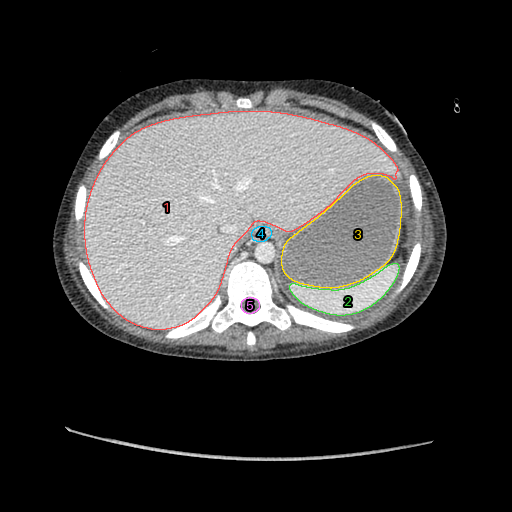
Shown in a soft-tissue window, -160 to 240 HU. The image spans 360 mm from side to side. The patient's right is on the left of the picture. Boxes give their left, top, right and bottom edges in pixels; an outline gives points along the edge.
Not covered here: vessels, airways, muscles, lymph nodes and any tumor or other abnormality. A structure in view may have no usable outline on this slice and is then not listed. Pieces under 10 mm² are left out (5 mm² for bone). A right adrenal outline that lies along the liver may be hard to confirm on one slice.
Axial CT, 12-year-old boy.
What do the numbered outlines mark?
1: liver
2: spleen
3: stomach
4: esophagus
5: spinal canal
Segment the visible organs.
Spinal canal at left=241, top=297, right=259, bottom=313. The esophagus is at left=251, top=226, right=271, bottom=241. The liver is at outline (228, 111) (287, 113) (346, 128) (379, 146) (397, 166) (396, 178) (382, 173) (358, 177) (323, 211) (292, 231) (255, 221) (232, 247) (216, 294) (194, 318) (166, 329) (136, 325) (123, 318) (106, 301) (88, 263) (84, 220) (94, 181) (112, 152) (141, 128) (173, 118). The spleen is at outline (392, 263) (397, 263) (399, 266) (397, 276) (392, 285) (375, 303) (356, 313) (336, 315) (318, 311) (301, 303) (289, 289) (291, 283) (319, 289) (337, 290) (348, 288) (362, 282). Stomach at outline (371, 175) (387, 177) (400, 195) (399, 235) (390, 259) (363, 279) (339, 287) (313, 286) (289, 278) (281, 265) (286, 241) (353, 184). The bones are at left=75, top=187, right=85, bottom=217; outline (81, 264) (84, 265) (91, 274) (105, 305) (101, 304) (95, 298) (85, 284) (80, 272); outline (115, 133) (117, 133) (118, 136) (114, 146) (105, 156) (101, 157) (100, 151) (102, 147); outline (243, 262) (252, 262) (263, 270) (269, 280) (271, 300) (278, 308) (287, 311) (292, 306) (318, 317) (346, 324) (349, 328) (341, 332) (324, 331) (298, 323) (291, 317) (285, 329) (268, 321) (254, 325) (236, 321) (222, 331) (216, 331) (209, 324) (185, 336) (170, 337) (172, 330) (194, 319) (217, 298) (220, 300) (217, 311) (220, 312) (226, 307) (229, 300) (227, 280) (229, 272) (235, 265) with a hole (249, 295) (260, 303) (260, 308) (252, 314) (240, 308) (240, 302); left=238, top=99, right=251, bottom=107; left=248, top=333, right=255, bottom=344; outline (374, 125) (381, 128) (390, 137) (395, 145) (394, 149) (389, 149) (381, 142) (373, 128); outline (416, 245) (419, 246) (419, 259) (413, 274) (407, 283) (403, 286) (402, 283) (404, 278) (404, 272) (412, 251); left=410, top=176, right=421, bottom=207. Skin surface: outline (194, 78) (326, 80) (366, 94) (397, 118) (429, 171) (445, 218) (445, 252) (439, 274) (427, 297) (409, 316) (367, 339) (323, 353) (260, 361) (225, 361) (165, 355) (135, 347) (101, 332) (74, 308) (58, 277) (52, 244) (64, 191) (82, 151) (101, 121) (126, 99) (154, 86).